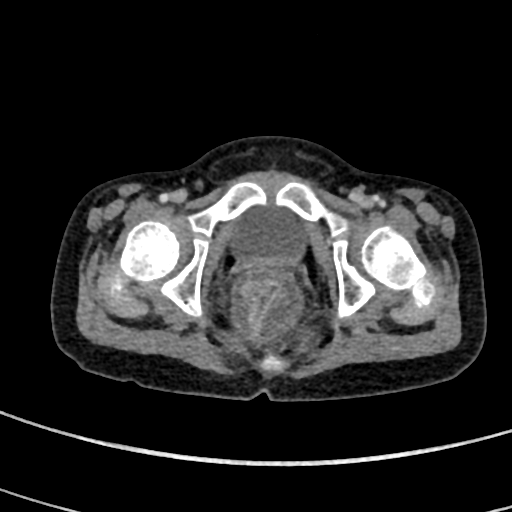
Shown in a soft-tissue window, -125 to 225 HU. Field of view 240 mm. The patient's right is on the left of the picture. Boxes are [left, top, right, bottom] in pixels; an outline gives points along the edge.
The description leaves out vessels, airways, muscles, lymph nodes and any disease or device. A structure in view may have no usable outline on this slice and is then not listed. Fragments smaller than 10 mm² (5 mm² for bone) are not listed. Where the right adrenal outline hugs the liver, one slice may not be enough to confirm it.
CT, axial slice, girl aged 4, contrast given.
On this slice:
| Organ or tissue | Where |
|---|---|
| Bladder | outline 267,203 286,207 300,221 306,233 306,243 299,255 290,258 261,256 241,251 232,245 232,233 241,217 251,207 |
| Rectum | outline 266,268 286,270 295,277 303,295 303,310 297,325 288,335 275,341 255,342 243,338 235,330 230,317 230,294 234,282 242,272 |
| Upper right femur | [109, 273, 121, 297]; outline 146,221 162,224 172,232 178,244 177,258 173,268 162,277 152,280 135,280 128,277 123,271 121,256 131,231 140,223 |
| Upper left femur | outline 377,228 391,229 408,243 424,268 424,277 434,291 433,299 428,305 418,307 415,304 415,291 411,287 400,290 393,289 381,282 366,268 362,258 362,249 367,238 |
| Remaining bones | outline 195,239 207,242 207,252 199,283 199,303 201,312 199,315 186,312 161,290 166,282 176,277 191,262 196,249 194,245; outline 245,182 255,184 262,190 265,195 264,203 253,203 231,219 217,220 211,228 209,235 193,229 189,219 191,217 207,210 217,203 234,186; outline 293,182 306,187 327,213 331,214 332,216 338,215 342,217 347,222 347,227 336,235 333,235 333,230 328,219 324,215 321,215 315,220 309,220 301,216 289,206 278,204 276,199 278,192 287,184; outline 340,240 344,240 347,243 345,249 345,258 347,263 352,266 362,278 369,282 374,289 373,294 361,306 349,315 344,316 340,316 338,310 340,290 334,262 334,243 |
| Body surface (skin) | outline 253,136 308,140 365,170 433,184 462,204 477,234 486,299 483,344 475,359 462,372 444,382 404,392 285,404 266,399 215,399 147,389 90,373 63,352 52,330 50,297 62,236 81,199 95,187 114,178 177,168 217,146 |